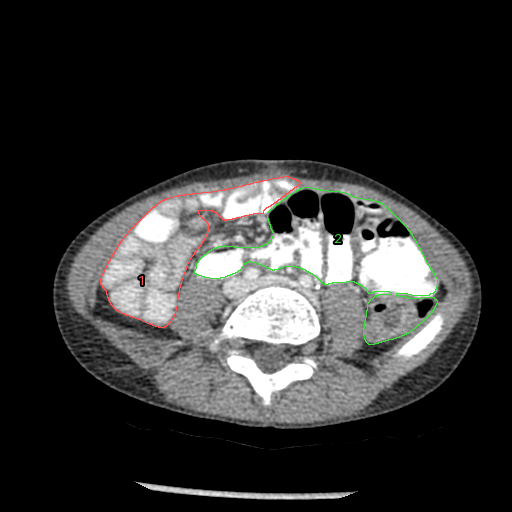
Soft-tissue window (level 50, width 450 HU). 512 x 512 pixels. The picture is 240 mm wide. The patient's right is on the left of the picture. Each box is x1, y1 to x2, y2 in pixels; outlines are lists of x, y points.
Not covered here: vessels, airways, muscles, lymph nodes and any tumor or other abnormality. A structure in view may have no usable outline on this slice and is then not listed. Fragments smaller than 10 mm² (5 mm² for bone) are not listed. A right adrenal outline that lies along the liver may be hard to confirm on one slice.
Transverse CT slice, male aged 6, with intravenous and oral contrast.
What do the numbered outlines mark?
1: small intestine
2: large intestine
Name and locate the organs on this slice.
| Label | Position |
|---|---|
| Small intestine | outline [283, 176, 300, 183, 263, 213, 224, 220, 211, 210, 198, 211, 208, 223, 208, 231, 187, 264, 175, 314, 166, 326, 158, 327, 126, 315, 110, 304, 100, 284, 101, 275, 123, 237, 157, 203, 173, 196, 223, 190] |
| Large intestine | outline [303, 187, 340, 191, 378, 201, 407, 227, 437, 278, 436, 289, 429, 295, 396, 294, 409, 298, 434, 297, 437, 300, 432, 312, 415, 328, 399, 337, 368, 344, 363, 335, 367, 303, 378, 294, 391, 293, 368, 293, 353, 281, 324, 284, 295, 266, 272, 270, 249, 261, 225, 277, 209, 278, 194, 273, 198, 260, 213, 248, 266, 244, 273, 235, 267, 212] |
| Skeleton | outline [266, 287, 286, 289, 303, 297, 318, 318, 318, 334, 298, 344, 221, 335, 226, 322, 237, 307]; outline [233, 351, 237, 352, 237, 355, 252, 360, 265, 374, 273, 374, 289, 364, 304, 363, 305, 359, 312, 360, 315, 367, 312, 367, 313, 372, 308, 378, 294, 380, 285, 387, 272, 391, 269, 403, 265, 404, 264, 399, 254, 389, 248, 378, 243, 374, 234, 371, 227, 363, 227, 359]; outline [438, 314, 442, 319, 442, 323, 440, 326, 441, 328, 426, 346, 409, 357, 398, 355, 397, 354, 399, 350] |
| Outer skin contour | outline [240, 159, 311, 160, 352, 170, 402, 195, 460, 241, 471, 256, 479, 277, 479, 319, 466, 354, 441, 385, 405, 407, 375, 417, 309, 429, 272, 429, 201, 419, 150, 405, 110, 387, 78, 362, 62, 337, 53, 301, 56, 271, 70, 243, 97, 217, 146, 188, 194, 168] |